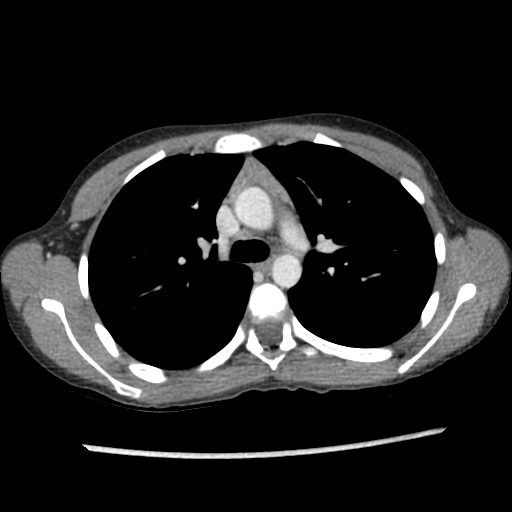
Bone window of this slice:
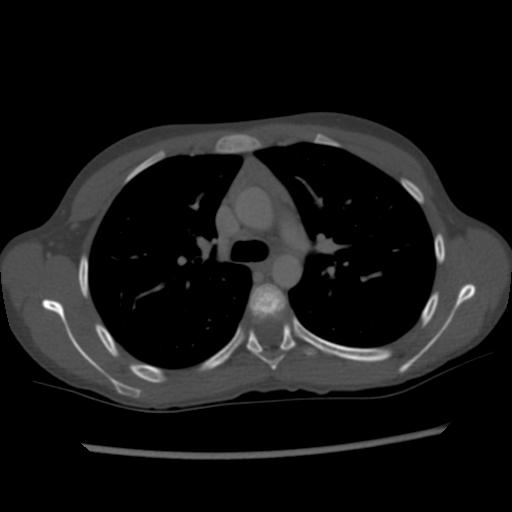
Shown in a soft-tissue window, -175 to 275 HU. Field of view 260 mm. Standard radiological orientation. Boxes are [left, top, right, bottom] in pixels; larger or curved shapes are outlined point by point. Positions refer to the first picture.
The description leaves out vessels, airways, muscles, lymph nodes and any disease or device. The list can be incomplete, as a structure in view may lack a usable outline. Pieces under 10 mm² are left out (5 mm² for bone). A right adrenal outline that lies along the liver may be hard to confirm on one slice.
Transverse CT slice, 10 y, girl, IV and oral contrast given.
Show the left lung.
Outline 298,142 341,148 361,158 398,182 425,216 435,256 431,291 414,325 389,343 355,347 330,341 307,329 290,305 288,291 302,277 306,257 311,252 333,254 346,247 323,233 318,233 313,241 308,236 288,190 256,156 258,150 with a hole 300,177 322,198 321,206 315,203 298,179 with a hole 329,265 336,269 332,278 322,273 with a hole 375,271 381,274 364,282 360,280 363,275.
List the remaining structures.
- Spinal canal: [257, 321, 282, 345]
- Right lung: outline 200,154 237,154 242,158 241,166 215,212 216,236 207,239 198,235 195,238 201,259 206,260 214,250 219,262 230,262 234,244 249,240 262,242 267,247 267,255 260,261 242,262 251,272 251,288 231,338 195,365 168,369 138,359 113,337 92,300 88,260 98,227 125,185 166,158 with a hole 200,194 200,206 193,210 189,206 with a hole 159,283 164,286 160,290 140,298 137,296
- Thymus: outline 248,156 254,157 277,180 282,188 280,193 274,193 257,183 247,185 234,193 230,192
- Esophagus: [251, 259, 272, 276]
- Skeleton: outline 45,298 56,300 63,306 65,319 69,329 80,347 105,373 127,386 137,388 140,390 138,396 135,397 133,395 118,392 110,380 84,358 70,340 60,317 55,312 49,311 42,306 42,301; [78, 257, 87, 296]; [95, 324, 117, 356]; outline 160,151 164,153 164,155 160,159 145,167 128,180 125,180 128,174 134,168; [130, 364, 163, 383]; outline 239,328 243,333 243,339 229,356 219,365 210,369 203,369 203,364 224,348 232,340; [216, 134, 260, 152]; outline 251,331 255,335 258,343 261,346 262,349 260,353 264,357 269,360 273,360 283,355 274,369 246,346 248,342 248,336; [249, 284, 285, 317]; outline 293,318 295,318 311,334 333,344 349,348 384,349 389,352 389,356 383,360 371,362 346,359 318,349 296,335 293,330 291,331 291,337 295,344 289,349 283,350 280,348 280,344 283,339 283,328 285,324 291,326; [314, 134, 338, 145]; outline 468,283 473,284 475,286 475,293 473,296 459,305 450,322 436,340 406,370 401,372 399,368 404,363 415,356 438,332 450,314 460,288 464,284; [401, 179, 423, 202]; [422, 293, 438, 325]; [434, 234, 445, 262]
- Outer skin contour: outline 319,112 362,118 407,139 428,160 453,203 510,243 510,299 492,328 474,346 423,375 390,386 324,393 255,392 200,406 164,410 126,407 66,383 47,371 23,347 1,300 1,248 42,224 54,212 78,174 97,155 128,136 161,126 230,123